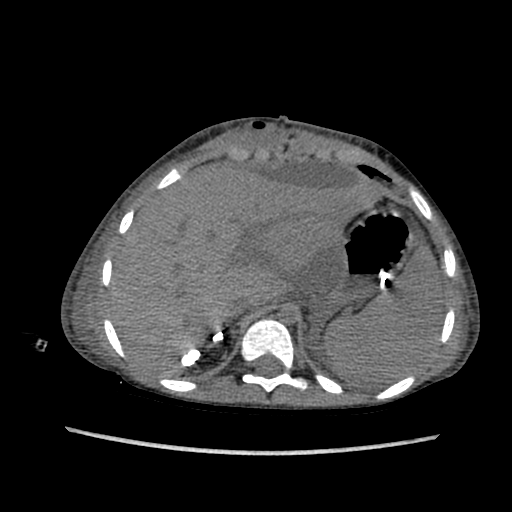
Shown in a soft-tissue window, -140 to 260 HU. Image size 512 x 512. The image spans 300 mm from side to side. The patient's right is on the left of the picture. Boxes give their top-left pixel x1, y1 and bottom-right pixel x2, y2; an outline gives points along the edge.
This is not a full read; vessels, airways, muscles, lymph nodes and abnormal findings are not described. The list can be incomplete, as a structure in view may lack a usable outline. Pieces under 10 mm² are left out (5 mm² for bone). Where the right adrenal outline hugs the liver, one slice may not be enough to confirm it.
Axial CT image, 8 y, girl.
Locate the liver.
Outline [215, 164, 241, 166, 274, 180, 313, 188, 339, 188, 366, 178, 379, 186, 381, 195, 291, 275, 291, 285, 286, 292, 224, 319, 197, 346, 181, 356, 182, 369, 177, 375, 162, 377, 139, 365, 120, 339, 111, 309, 114, 264, 134, 220, 146, 205, 189, 173].
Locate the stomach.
Outline [388, 206, 403, 208, 415, 224, 412, 251, 397, 277, 386, 290, 362, 301, 351, 304, 328, 301, 326, 295, 340, 282, 344, 272, 344, 234, 368, 212].
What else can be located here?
Spinal canal: x1=252 y1=356 x2=283 y2=377
Spleen: outline [419, 231, 433, 254, 444, 293, 443, 321, 435, 348, 416, 371, 382, 389, 356, 387, 343, 379, 328, 361, 322, 345, 323, 332, 334, 318, 357, 314, 391, 288, 415, 251]
Bones: x1=102 y1=260 x2=111 y2=285; outline [107, 320, 114, 329, 123, 355, 119, 354, 116, 351, 107, 337, 104, 327, 104, 323]; x1=120 y1=212 x2=132 y2=232; x1=158 y1=169 x2=179 y2=187; x1=161 y1=380 x2=194 y2=391; x1=242 y1=320 x2=292 y2=367; outline [284, 373, 286, 373, 292, 379, 304, 382, 305, 387, 302, 388, 288, 383, 279, 383, 272, 389, 267, 391, 259, 383, 251, 383, 243, 380, 243, 377, 247, 374, 250, 374, 254, 377, 259, 376, 266, 379, 271, 379]; x1=317 y1=375 x2=341 y2=393; outline [410, 377, 413, 380, 410, 385, 403, 391, 385, 398, 378, 397, 382, 392, 394, 384]; x1=411 y1=191 x2=430 y2=218; x1=441 y1=311 x2=454 y2=341; x1=444 y1=250 x2=455 y2=275
Skin surface: outline [276, 116, 347, 132, 382, 146, 407, 167, 439, 207, 465, 255, 479, 302, 477, 339, 467, 360, 456, 373, 397, 401, 364, 409, 236, 409, 187, 403, 142, 391, 91, 363, 70, 344, 60, 317, 64, 289, 86, 243, 118, 197, 151, 164, 189, 136, 228, 120]